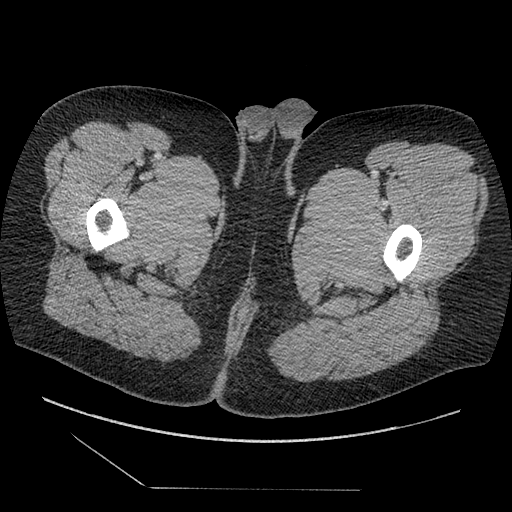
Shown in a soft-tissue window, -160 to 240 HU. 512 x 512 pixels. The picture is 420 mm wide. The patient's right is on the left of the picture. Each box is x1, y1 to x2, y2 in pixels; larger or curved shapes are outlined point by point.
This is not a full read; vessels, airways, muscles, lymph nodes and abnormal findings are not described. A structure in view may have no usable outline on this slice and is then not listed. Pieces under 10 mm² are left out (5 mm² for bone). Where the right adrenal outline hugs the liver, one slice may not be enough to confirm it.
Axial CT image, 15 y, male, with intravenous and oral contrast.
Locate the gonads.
At x1=239 y1=108 x2=270 y2=131; x1=276 y1=99 x2=311 y2=134.
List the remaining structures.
- Bone: x1=85 y1=198 x2=128 y2=250; x1=383 y1=224 x2=422 y2=280
- Body surface (skin): outline [117, 85, 176, 92, 202, 100, 228, 116, 250, 106, 273, 106, 284, 100, 298, 99, 311, 107, 315, 124, 352, 112, 405, 104, 442, 106, 466, 115, 475, 125, 491, 157, 510, 222, 510, 289, 499, 332, 487, 360, 351, 409, 306, 417, 262, 419, 231, 413, 215, 403, 179, 407, 146, 401, 20, 345, 8, 318, 0, 272, 1, 221, 16, 167, 36, 125, 50, 106, 82, 90]